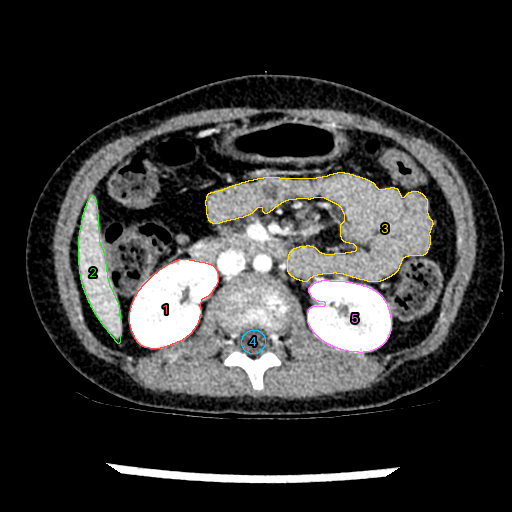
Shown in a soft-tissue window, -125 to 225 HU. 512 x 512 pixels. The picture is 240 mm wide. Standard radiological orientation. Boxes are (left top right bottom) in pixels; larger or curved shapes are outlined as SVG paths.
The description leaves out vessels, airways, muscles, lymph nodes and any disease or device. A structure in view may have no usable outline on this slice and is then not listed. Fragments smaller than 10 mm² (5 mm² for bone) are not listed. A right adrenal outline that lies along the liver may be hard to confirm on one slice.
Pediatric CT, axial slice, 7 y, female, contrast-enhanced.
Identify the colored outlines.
1: right kidney
2: liver
3: small intestine
4: spinal canal
5: left kidney
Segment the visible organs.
| Organ or tissue | Where |
|---|---|
| Liver | outline M91 195L95 197L97 205L99 241L105 255L107 277L120 310L121 335L119 343L114 340L94 313L80 279L78 236L84 208Z; 7.2 cm² |
| Large intestine | outline M143 219H154L163 223L173 233V239L169 247L156 258L150 275L131 295L122 296L115 291L109 278L107 255L101 239L102 232L113 220H120L128 225Z; outline M173 135H183L194 142L208 139L212 144V153L209 156L199 157L185 168L163 171L159 175V193L147 207H126L108 195L106 182L124 159L140 148L150 147L158 140Z; outline M370 136L377 137L388 148L397 147L407 152L414 163L427 175V182L419 187L409 189L392 179L388 170L382 164L364 153L362 144Z; outline M415 257L429 258L439 267L442 276L441 286L434 306L426 315L410 321H404L393 316L389 300L400 279L405 262Z; 26.6 cm² |
| Right kidney | outline M178 259L213 265L218 273V282L212 292L201 300L198 323L189 335L164 347H144L136 341L130 328L128 318L132 301L137 291L154 273Z; 12.2 cm² |
| Duodenum | outline M220 236H223L225 238V244L223 248L215 256L214 263L206 260L197 259L190 254L191 251L200 248L208 240Z; (257 242 286 258); 2.1 cm² |
| Small intestine | outline M337 172L365 178L379 189L397 188L402 197L411 191L422 193L427 199V212L433 223L427 252L404 257L398 270L380 281H367L335 272L314 275L302 281L287 271L288 254L293 248L309 245L325 254L356 249L352 243L341 239L340 224L344 214L337 204L323 197L297 198L286 200L267 213L258 207L243 217L219 223L208 220L205 200L210 192L263 177L315 178Z; 28.2 cm² |
| Stomach | outline M282 120L310 122L337 130L346 136L349 148L338 157L311 163L252 162L232 157L225 151L223 142L228 134Z; 9.6 cm² |
| Pancreas | (227 233 250 251) |
| Spinal canal | (241 330 265 353) |
| Left kidney | outline M321 280L352 282L378 292L387 303L391 317V330L386 341L373 350L358 352L343 350L321 340L307 322L308 309L325 304L312 298L308 292L313 283Z; 10.8 cm² |
| Bones | outline M235 351L244 354L252 360L259 359L265 353L270 352L277 357L280 361V364L277 366L267 368L262 376L263 387L261 389H254L247 372L242 367L238 365L229 366L224 363L227 357Z; (246 309 270 325); (264 295 286 314) |
| Skin surface | outline M255 74L318 78L379 98L449 136L467 154L485 181L497 209L505 247L499 295L485 328L469 351L447 373L423 389L379 407L310 416L200 414L158 409L118 398L89 381L60 353L43 327L28 286L26 242L38 198L63 160L90 135L128 114L205 84Z |